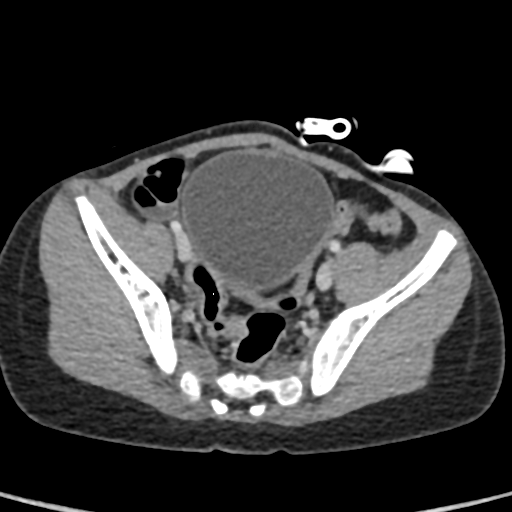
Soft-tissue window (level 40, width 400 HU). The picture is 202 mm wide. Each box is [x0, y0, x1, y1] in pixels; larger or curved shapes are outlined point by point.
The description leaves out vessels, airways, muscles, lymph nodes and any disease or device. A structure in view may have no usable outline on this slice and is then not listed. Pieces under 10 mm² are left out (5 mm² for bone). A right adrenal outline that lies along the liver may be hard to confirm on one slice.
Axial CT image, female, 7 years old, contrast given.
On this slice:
Small bowel: outline 170,155 183,156 188,160 180,188 177,215 165,221 151,219 135,208 131,197 132,188 146,166; area 4.3 cm². Bladder: outline 243,149 273,151 309,165 322,177 333,201 331,225 317,250 289,278 258,290 236,287 206,264 188,234 182,209 184,186 198,167 215,156; area 25.6 cm². The large bowel is at outline 197,263 203,264 223,283 228,300 223,311 227,314 235,314 243,317 243,330 238,336 233,338 222,336 212,338 207,334 206,324 200,317 200,297 191,281 190,275 191,269; outline 320,249 321,251 314,261 309,282 301,297 301,302 294,310 288,313 271,308 254,308 247,302 234,295 230,290 230,288 233,288 241,292 251,292 266,299 272,297 278,292 288,290 293,286 302,269; outline 343,199 362,203 370,214 388,208 395,208 401,217 402,227 399,236 395,238 390,233 382,235 378,231 371,231 365,220 360,217 356,217 352,221 346,234 338,233 327,238 334,221 336,204; area 8.3 cm². Rectum at [231, 310, 288, 369]; area 3.4 cm². Bone: outline 80,196 85,197 93,206 119,248 158,287 165,298 176,354 171,372 166,372 158,364 128,299 92,245 76,201; [181, 372, 199, 398]; [212, 400, 227, 413]; outline 230,373 232,373 237,378 245,378 249,375 255,376 262,382 272,382 277,380 286,381 292,377 296,377 301,384 300,395 293,403 282,404 271,389 264,388 259,389 249,397 239,398 226,392 217,382 218,379; [252, 406, 262, 413]; outline 441,230 449,233 456,243 433,275 376,321 332,387 325,393 315,394 311,385 313,356 331,323 343,311 368,302 395,286 422,260. Body surface (skin): outline 230,120 265,120 294,134 301,132 311,142 335,142 391,181 419,187 444,206 461,225 495,289 504,335 504,368 499,390 478,417 460,427 427,437 339,453 184,453 120,445 51,429 31,419 1,387 0,252 18,218 31,202 73,174 185,132.